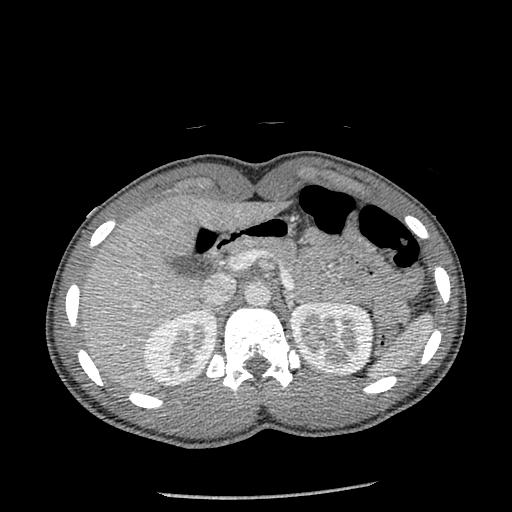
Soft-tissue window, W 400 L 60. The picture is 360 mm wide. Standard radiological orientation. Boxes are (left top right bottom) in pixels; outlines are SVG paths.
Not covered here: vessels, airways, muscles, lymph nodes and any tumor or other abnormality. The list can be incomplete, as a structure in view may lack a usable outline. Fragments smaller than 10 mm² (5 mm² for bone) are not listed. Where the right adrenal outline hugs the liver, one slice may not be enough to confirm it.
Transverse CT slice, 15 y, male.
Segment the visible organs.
- Liver: outline M179 195L230 202L292 201L266 217L232 229L212 230L201 225L191 252L177 251L167 257V270L174 277L199 285L198 302L195 307L161 321L145 337L141 360L159 390L128 389L109 380L88 352L80 320L83 285L97 253L126 219L155 202Z
- Right kidney: outline M196 310H204L216 320L217 335L209 359L202 370L187 381L173 385L157 382L144 362L143 352L147 338L161 324Z
- Gallbladder: (169 255 214 280)
- Large intestine: outline M202 228L213 232H217L219 233V235L204 252L197 254L195 252V248L198 240L199 231Z; outline M314 183L348 192L394 215L419 242L422 250L419 261L408 269L395 268L360 234L353 215L342 235L336 239L317 244L304 239L301 231L302 215L295 196L301 188Z; (374 324 399 355)
- Duodenum: outline M272 217L281 218L288 223L289 229L287 236L282 238L246 237L227 249L217 260L210 259L207 256L206 252L225 234Z
- Pancreas: outline M247 239L293 240L295 242L297 249V258L294 268L292 270L286 269L273 253L265 249H248L236 254L228 252L231 248Z
- Spinal canal: (245 357 268 373)
- Left adrenal gland: (283 291 303 311)
- Left kidney: outline M318 302L353 304L369 315L372 326L371 350L366 363L356 372L340 375L323 371L311 365L298 349L290 326V316L298 306Z
- Small intestine: outline M352 220L357 233L394 270L407 272L421 266L423 283L421 289L407 299L410 316L405 325L376 322L372 309L364 303L308 300L297 292L294 273L300 250L339 240Z
- Spleen: outline M425 312L431 314L432 328L420 350L397 371L379 378L366 377L370 367L404 330L418 316Z
- Skeleton: (66 286 79 325); outline M82 350L89 356L96 367L102 381L100 385L97 384L81 366L78 359V353Z; outline M105 222H112L113 228L100 242L95 245H92L90 243L92 235Z; (130 392 161 408); outline M242 308H262L278 319L289 348L296 353L299 360L297 367L289 369L291 380L287 385H282L273 376L264 375L270 362L256 346L253 354L243 362V367L250 377L236 389L225 385L223 376L212 378L207 375L213 356L215 354L223 358L226 356L224 349L226 324L232 314Z; (365 376 395 393); outline M408 216L416 218L422 224L427 232V235L425 237H420L410 228L406 222V218Z; outline M435 331L439 332L441 335L438 347L434 354L424 363L422 362L424 347L430 336Z; (434 268 449 301)
- Outer skin contour: outline M304 150L331 154L377 172L417 199L444 229L463 275L466 318L458 352L442 379L419 401L367 429L324 437L266 429L235 443L211 449H184L142 437L119 429L86 409L65 386L50 358L46 341V309L60 260L87 215L133 180L175 160L219 154L261 162Z